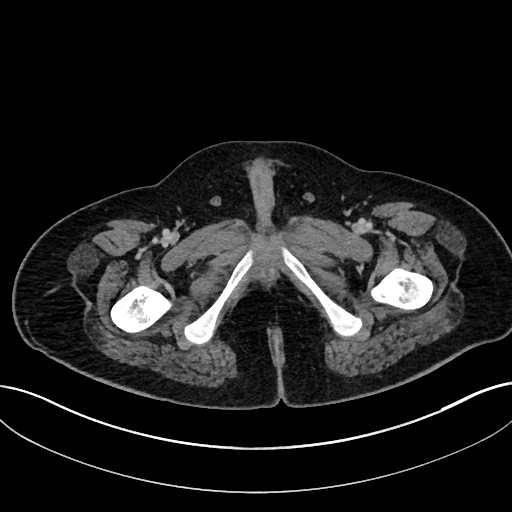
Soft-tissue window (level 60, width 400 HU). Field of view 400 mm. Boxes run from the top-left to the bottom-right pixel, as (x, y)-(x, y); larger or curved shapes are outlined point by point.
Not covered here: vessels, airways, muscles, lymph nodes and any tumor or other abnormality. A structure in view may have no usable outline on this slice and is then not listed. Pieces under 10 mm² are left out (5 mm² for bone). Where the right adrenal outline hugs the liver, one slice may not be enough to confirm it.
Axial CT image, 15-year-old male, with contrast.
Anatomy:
| Label | Position |
|---|---|
| Right proximal femur | (110, 286)-(169, 331) |
| Left proximal femur | (372, 269)-(432, 309) |
| Other bones | outline (249, 252) (251, 259) (250, 265) (224, 301) (215, 320) (215, 324) (210, 337) (201, 343) (190, 341) (186, 337) (184, 332) (185, 328) (203, 315) (215, 303) (226, 287) (236, 266); outline (285, 249) (303, 266) (310, 278) (326, 296) (335, 304) (361, 321) (361, 326) (355, 333) (351, 335) (343, 335) (335, 329) (321, 302) (286, 263) (284, 256) |
| Outer skin contour | outline (237, 140) (310, 144) (358, 168) (414, 178) (468, 201) (488, 218) (511, 249) (510, 334) (469, 349) (409, 383) (368, 397) (315, 407) (279, 403) (237, 411) (178, 405) (117, 389) (55, 361) (22, 338) (12, 312) (14, 281) (32, 245) (52, 225) (89, 204) (158, 182) (204, 148) |